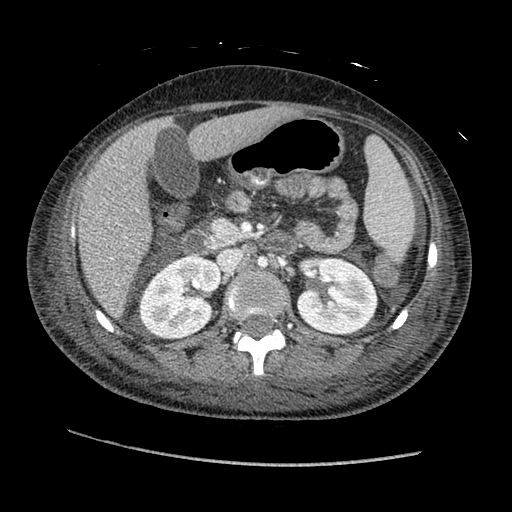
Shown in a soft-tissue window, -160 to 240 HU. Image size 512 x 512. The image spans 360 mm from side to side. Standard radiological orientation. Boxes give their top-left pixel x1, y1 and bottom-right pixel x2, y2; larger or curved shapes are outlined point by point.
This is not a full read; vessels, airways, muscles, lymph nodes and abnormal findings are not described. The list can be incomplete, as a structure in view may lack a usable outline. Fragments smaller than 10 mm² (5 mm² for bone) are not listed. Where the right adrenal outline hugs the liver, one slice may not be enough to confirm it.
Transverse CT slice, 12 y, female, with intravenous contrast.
Outlined structures:
| Label | Position |
|---|---|
| Liver | outline [168, 114, 174, 119, 161, 125, 153, 134, 146, 169, 152, 238, 131, 280, 123, 311, 114, 317, 98, 301, 84, 274, 78, 232, 82, 193, 95, 164, 117, 138, 140, 122]; outline [270, 106, 293, 108, 304, 112, 304, 114, 284, 119, 269, 129, 258, 141, 237, 147, 213, 159, 201, 160, 196, 155, 191, 142, 191, 133, 200, 125, 217, 118] |
| Right kidney | outline [186, 256, 206, 258, 218, 266, 219, 283, 208, 297, 211, 315, 191, 334, 164, 337, 151, 331, 143, 323, 140, 315, 142, 297, 151, 281, 165, 266] |
| Gallbladder | outline [165, 126, 174, 126, 182, 132, 197, 162, 197, 184, 193, 191, 185, 197, 174, 195, 166, 190, 156, 178, 153, 170, 152, 149, 154, 140, 157, 133] |
| Large intestine | x1=155 y1=203 x2=187 y2=238; x1=372 y1=255 x2=398 y2=287 |
| Duodenum | x1=182 y1=230 x2=210 y2=255; x1=263 y1=230 x2=295 y2=253 |
| Pancreas | x1=210 y1=218 x2=245 y2=243 |
| Small intestine | x1=226 y1=190 x2=252 y2=213; outline [295, 174, 320, 177, 339, 176, 344, 180, 348, 192, 357, 203, 357, 212, 354, 237, 343, 251, 339, 253, 318, 251, 298, 237, 295, 227, 297, 222, 302, 219, 313, 221, 326, 236, 331, 236, 336, 228, 339, 204, 328, 197, 313, 199, 305, 195, 299, 199, 292, 199, 280, 195, 276, 189, 276, 183] |
| Stomach | outline [300, 118, 321, 120, 338, 133, 342, 152, 332, 168, 319, 172, 297, 169, 286, 174, 275, 174, 261, 187, 252, 187, 235, 177, 231, 168, 231, 159, 235, 152, 258, 144, 276, 127] |
| Spinal canal | x1=242 y1=313 x2=269 y2=336 |
| Left kidney | outline [326, 258, 338, 258, 353, 264, 368, 277, 375, 290, 377, 301, 372, 316, 351, 333, 324, 333, 307, 323, 298, 312, 298, 299, 311, 283, 309, 267] |
| Spleen | outline [373, 133, 383, 139, 397, 159, 413, 200, 413, 228, 407, 249, 400, 261, 375, 243, 364, 223, 363, 205, 369, 173, 363, 149, 367, 137] |
| Bones | x1=96 y1=311 x2=113 y2=331; outline [275, 330, 278, 330, 283, 336, 284, 344, 279, 349, 271, 349, 266, 352, 262, 366, 263, 372, 260, 374, 256, 374, 254, 373, 252, 355, 246, 350, 243, 351, 238, 349, 238, 342, 234, 341, 234, 337, 236, 333, 239, 332, 240, 338, 246, 335, 258, 341, 264, 336, 274, 335]; x1=392 y1=311 x2=407 y2=328; x1=428 y1=244 x2=437 y2=266 |
| Skin surface | outline [230, 64, 259, 64, 308, 72, 364, 94, 400, 118, 428, 144, 457, 193, 471, 249, 471, 283, 463, 315, 450, 341, 423, 376, 398, 396, 376, 407, 346, 417, 318, 421, 218, 419, 151, 407, 117, 395, 91, 379, 57, 347, 36, 313, 26, 273, 28, 236, 42, 194, 66, 155, 96, 125, 147, 90, 182, 74] |